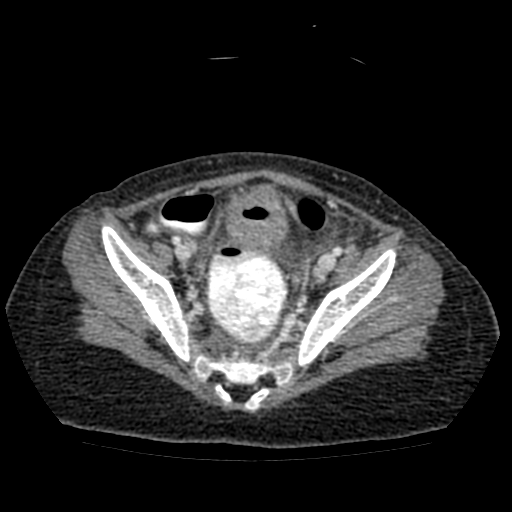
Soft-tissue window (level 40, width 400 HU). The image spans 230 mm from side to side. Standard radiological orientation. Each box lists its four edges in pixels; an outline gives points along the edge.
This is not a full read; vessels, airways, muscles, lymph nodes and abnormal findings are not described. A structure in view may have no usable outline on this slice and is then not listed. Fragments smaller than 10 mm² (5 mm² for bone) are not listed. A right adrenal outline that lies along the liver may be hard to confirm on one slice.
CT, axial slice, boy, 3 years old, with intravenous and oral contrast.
Anatomy:
- Large bowel: left=158, top=192, right=216, bottom=236; left=211, top=244, right=250, bottom=263; left=297, top=197, right=328, bottom=231; area 6.5 cm²
- Rectum: outline (250, 256) (264, 256) (274, 262) (286, 287) (285, 301) (275, 324) (265, 338) (254, 343) (239, 341) (218, 325) (212, 319) (208, 305) (211, 270) (221, 264); area 10.9 cm²
- Bladder: outline (263, 184) (268, 184) (277, 191) (280, 203) (289, 220) (286, 236) (278, 244) (268, 248) (256, 247) (234, 240) (224, 222) (225, 207) (231, 197); area 6.5 cm²
- Bone: outline (105, 226) (110, 227) (143, 263) (168, 281) (181, 311) (181, 319) (187, 327) (188, 360) (181, 358) (173, 350) (161, 331) (151, 321) (137, 296) (113, 268) (102, 237) (102, 229); outline (201, 356) (206, 356) (211, 362) (218, 364) (246, 362) (249, 364) (265, 366) (271, 369) (268, 369) (265, 372) (260, 373) (253, 381) (242, 381) (232, 380) (222, 370) (212, 368) (211, 376) (207, 380) (202, 380) (197, 376) (194, 371) (194, 363); left=216, top=385, right=230, bottom=401; left=246, top=389, right=268, bottom=408; left=273, top=361, right=291, bottom=385; outline (388, 250) (395, 254) (394, 264) (381, 290) (310, 361) (300, 364) (298, 358) (305, 331) (324, 298) (332, 290) (365, 271)
- Body surface (skin): outline (226, 151) (302, 156) (363, 177) (413, 214) (475, 277) (493, 308) (497, 333) (476, 384) (449, 421) (433, 431) (402, 439) (286, 450) (164, 443) (111, 435) (75, 427) (55, 413) (26, 367) (7, 313) (8, 297) (30, 254) (64, 214) (90, 196) (157, 166)